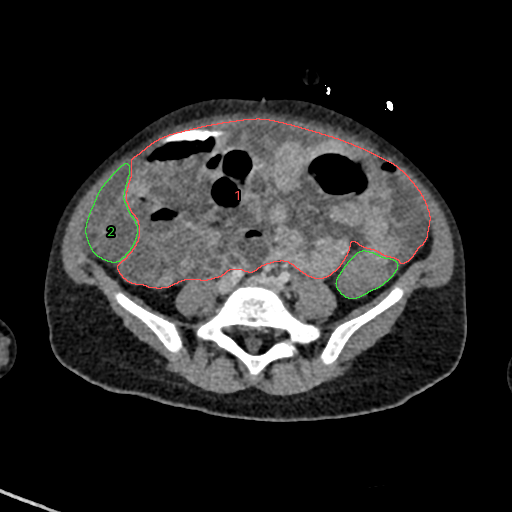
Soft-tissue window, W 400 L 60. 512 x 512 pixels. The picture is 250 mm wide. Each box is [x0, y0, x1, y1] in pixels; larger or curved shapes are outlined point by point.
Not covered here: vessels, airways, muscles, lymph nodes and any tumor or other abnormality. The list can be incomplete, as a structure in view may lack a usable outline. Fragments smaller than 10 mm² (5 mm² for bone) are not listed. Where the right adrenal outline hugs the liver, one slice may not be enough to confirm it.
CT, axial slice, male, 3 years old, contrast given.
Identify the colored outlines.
1: small bowel
2: large bowel
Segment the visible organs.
The large bowel is at outline 124,163 129,165 129,175 123,198 137,225 137,234 132,247 125,256 119,261 111,262 102,259 92,251 86,237 85,227 99,190; [335, 250, 398, 298]. Small bowel: outline 256,118 283,122 338,138 396,165 414,183 427,205 430,220 423,244 408,261 400,263 393,257 352,241 340,266 323,278 308,276 282,260 267,263 252,272 230,269 211,279 185,279 161,288 131,283 123,278 117,265 132,250 139,236 138,221 126,201 131,159 169,134. The bone is at outline 119,294 125,296 146,311 172,324 179,337 179,348 175,351 170,350 144,321 126,309 118,301 117,296; outline 245,287 263,288 274,293 287,312 299,322 315,328 318,332 317,336 308,341 295,341 287,330 279,327 240,323 223,326 221,332 253,356 262,355 281,343 292,347 288,356 273,359 259,371 252,373 235,354 198,333 202,326 219,313 235,291; outline 397,288 401,291 401,296 399,299 358,327 347,339 334,360 329,363 325,362 322,358 322,354 334,331 342,324 364,314 375,307 394,289. Body surface (skin): outline 1,324 11,333 15,343 15,355 13,361 9,368 3,373 1,373 1,370 6,366 12,354 12,344 6,332 1,328; outline 210,98 300,98 318,102 380,134 429,178 455,219 465,260 467,331 461,356 448,375 408,401 374,413 317,421 254,421 220,417 109,391 83,379 60,362 48,334 44,282 52,238 62,211 84,179 123,142 164,114.